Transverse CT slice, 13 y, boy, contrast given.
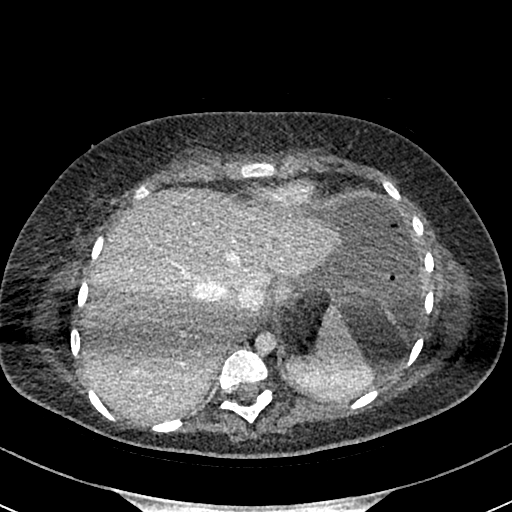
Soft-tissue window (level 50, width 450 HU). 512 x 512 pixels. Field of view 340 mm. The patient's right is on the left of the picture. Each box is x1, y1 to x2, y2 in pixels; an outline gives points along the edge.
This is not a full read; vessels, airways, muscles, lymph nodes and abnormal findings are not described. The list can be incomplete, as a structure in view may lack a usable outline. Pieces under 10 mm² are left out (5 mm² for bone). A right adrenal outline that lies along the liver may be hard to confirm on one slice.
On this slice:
- Spinal canal: x1=236 y1=385 x2=256 y2=400
- Heart: x1=249 y1=178 x2=315 y2=211; 6.4 cm²
- Esophagus: x1=267 y1=277 x2=295 y2=306; 3.0 cm²
- Liver: outline [176, 186, 223, 192, 270, 212, 319, 222, 334, 229, 340, 240, 330, 255, 306, 273, 276, 275, 266, 287, 253, 283, 242, 286, 237, 301, 247, 310, 261, 313, 258, 327, 228, 352, 204, 395, 188, 412, 170, 420, 143, 420, 112, 409, 86, 381, 82, 369, 82, 315, 92, 270, 104, 249, 107, 236, 142, 200]; 161.0 cm²
- Spleen: outline [329, 306, 338, 311, 373, 374, 371, 384, 352, 398, 329, 399, 313, 393, 296, 383, 285, 367, 288, 358, 306, 356, 314, 351, 322, 319]; 20.3 cm²
- Bones: x1=71 y1=330 x2=79 y2=355; x1=78 y1=282 x2=88 y2=306; outline [90, 390, 93, 391, 102, 405, 113, 417, 112, 420, 102, 414, 90, 401]; x1=92 y1=237 x2=103 y2=259; x1=134 y1=186 x2=147 y2=200; x1=152 y1=419 x2=181 y2=432; x1=219 y1=350 x2=267 y2=391; outline [265, 390, 269, 390, 271, 392, 271, 400, 258, 412, 253, 421, 251, 422, 249, 422, 232, 409, 226, 409, 220, 406, 226, 400, 229, 402, 234, 402, 239, 406, 249, 407, 256, 402, 257, 397]; x1=242 y1=163 x2=273 y2=176; outline [371, 391, 375, 391, 377, 394, 370, 402, 361, 407, 352, 408, 351, 406, 358, 399]; x1=384 y1=182 x2=399 y2=199; x1=407 y1=339 x2=422 y2=365; x1=412 y1=217 x2=423 y2=235; x1=424 y1=253 x2=433 y2=272; x1=424 y1=292 x2=433 y2=312
- Skin surface: outline [194, 112, 340, 114, 397, 132, 435, 160, 456, 182, 482, 221, 497, 252, 510, 294, 510, 322, 501, 352, 490, 373, 474, 392, 435, 417, 370, 441, 298, 457, 256, 461, 216, 459, 133, 447, 93, 433, 21, 395, 0, 368, 0, 282, 1, 272, 26, 221, 58, 177, 98, 142, 142, 122]